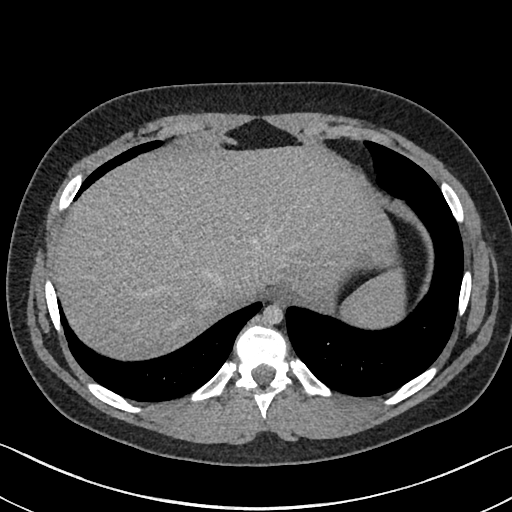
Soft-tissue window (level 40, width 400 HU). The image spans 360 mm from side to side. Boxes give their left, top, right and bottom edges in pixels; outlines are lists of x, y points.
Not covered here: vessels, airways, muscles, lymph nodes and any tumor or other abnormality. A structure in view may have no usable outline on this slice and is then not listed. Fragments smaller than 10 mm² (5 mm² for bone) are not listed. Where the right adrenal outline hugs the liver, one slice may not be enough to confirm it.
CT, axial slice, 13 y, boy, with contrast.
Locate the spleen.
Outline (393, 268) (402, 268) (404, 271) (406, 311) (403, 317) (396, 323) (380, 329) (368, 329) (344, 321) (340, 315) (342, 301) (365, 283).
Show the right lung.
Outline (256, 303) (260, 304) (259, 310) (241, 327) (221, 366) (195, 389) (159, 401) (126, 397) (99, 383) (76, 360) (65, 333) (66, 324) (83, 345) (110, 360) (144, 362) (179, 350) (223, 318); outline (155, 141) (159, 142) (159, 144) (156, 147) (149, 149) (147, 151) (142, 151) (134, 157) (116, 165) (106, 171) (85, 188) (82, 188) (84, 181) (95, 170) (109, 160) (119, 156) (123, 152) (131, 148) (139, 146) (141, 144).
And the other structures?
- Liver: outline (183, 143) (211, 144) (237, 151) (307, 146) (331, 156) (357, 175) (379, 200) (397, 242) (399, 263) (350, 277) (339, 292) (332, 315) (298, 305) (295, 294) (289, 289) (274, 288) (265, 296) (229, 312) (163, 355) (121, 360) (96, 351) (73, 330) (54, 274) (56, 247) (66, 218) (77, 200) (111, 172) (149, 152)
- Spinal canal: left=253, top=366, right=274, bottom=384
- Esophagus: left=272, top=290, right=292, bottom=307
- Left lung: outline (369, 142) (404, 156) (435, 183) (457, 225) (463, 268) (453, 326) (439, 354) (420, 373) (394, 389) (376, 395) (353, 395) (327, 385) (300, 358) (288, 334) (286, 311) (292, 307) (302, 308) (365, 332) (389, 330) (401, 324) (430, 291) (436, 267) (436, 250) (430, 230) (405, 199) (388, 192) (378, 182) (374, 158) (367, 147)
- Bones: outline (48, 282) (51, 284) (56, 297) (57, 310) (59, 316) (58, 329) (54, 325) (51, 318) (46, 301) (45, 287); outline (77, 176) (80, 177) (79, 187) (68, 205) (60, 208) (60, 198) (63, 191) (68, 183); outline (90, 384) (95, 384) (109, 390) (121, 397) (129, 405) (134, 408) (138, 408) (139, 410) (127, 411) (102, 401) (91, 392) (89, 388); outline (226, 363) (235, 364) (235, 369) (224, 384) (220, 393) (211, 395) (203, 399) (193, 400) (192, 396) (210, 381); outline (254, 326) (270, 329) (278, 333) (283, 339) (285, 353) (282, 360) (287, 364) (288, 369) (285, 375) (290, 380) (283, 389) (273, 395) (265, 410) (265, 417) (262, 415) (254, 396) (256, 394) (273, 392) (276, 389) (270, 384) (275, 377) (276, 369) (266, 363) (260, 363) (250, 371) (252, 379) (256, 384) (254, 387) (246, 388) (236, 385) (236, 382) (242, 376) (238, 369) (242, 361) (238, 354) (237, 342) (248, 329); outline (297, 360) (301, 362) (312, 375) (329, 390) (329, 395) (322, 395) (319, 393) (312, 394) (306, 391) (303, 384) (294, 373) (293, 368) (290, 365) (290, 362) (295, 362); outline (433, 368) (435, 370) (433, 376) (425, 385) (417, 391) (395, 403) (386, 403) (404, 385); outline (443, 184) (446, 184) (457, 196) (463, 213) (463, 217) (461, 220) (458, 220) (453, 214) (442, 191); left=459, top=273, right=471, bottom=313
- Skin surface: outline (214, 82) (343, 82) (377, 88) (425, 108) (468, 146) (510, 215) (511, 339) (492, 379) (466, 409) (445, 421) (348, 457) (300, 465) (226, 467) (161, 457) (99, 435) (63, 415) (40, 390) (14, 341) (6, 303) (6, 270) (12, 232) (22, 198) (38, 164) (67, 128) (108, 100) (146, 88)